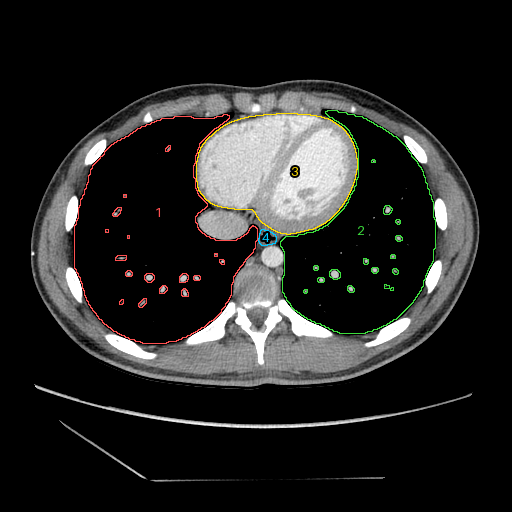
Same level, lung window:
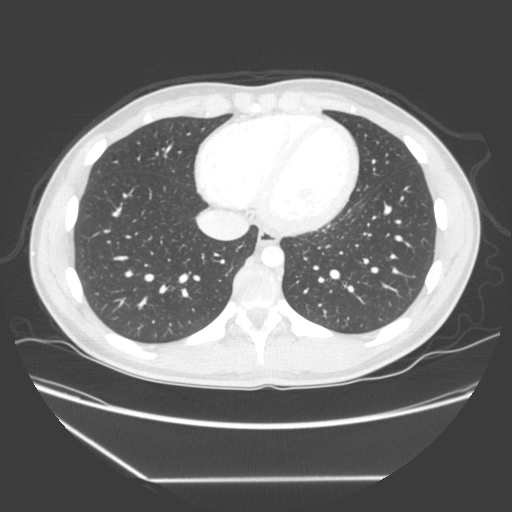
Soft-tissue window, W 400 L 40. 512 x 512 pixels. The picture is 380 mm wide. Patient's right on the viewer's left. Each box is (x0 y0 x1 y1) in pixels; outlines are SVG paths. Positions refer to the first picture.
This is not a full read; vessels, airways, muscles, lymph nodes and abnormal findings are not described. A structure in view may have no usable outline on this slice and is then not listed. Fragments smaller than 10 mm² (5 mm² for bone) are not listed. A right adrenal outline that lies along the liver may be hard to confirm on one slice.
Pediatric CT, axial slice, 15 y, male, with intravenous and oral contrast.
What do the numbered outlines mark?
1: right lung
2: left lung
3: heart
4: esophagus
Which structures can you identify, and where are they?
Right lung: outline M223 114L229 118L199 144L195 156V187L207 203L195 221L203 233L216 240H235L253 225L257 228L255 248L233 277L231 295L225 306L204 327L166 343H142L129 339L98 318L86 300L74 268V225L90 169L111 144L141 126L174 116L213 118Z with a hole M147 273L154 276L150 282L144 278Z with a hole M183 273L188 278L180 282L179 277Z
Heart: outline M276 113L310 114L332 120L351 138L357 158L353 185L339 210L313 229L290 234L271 229L251 209L210 203L198 190L196 181L198 152L216 130L240 118Z
Spinal canal: (247 307 267 324)
Esophagus: (258 229 276 245)
Left lung: outline M327 110L362 116L396 136L421 167L433 201L435 248L421 290L396 319L365 333H339L315 323L294 310L282 292L284 252L280 241L285 236L312 232L326 225L348 201L358 176L356 144L349 131L325 113Z with a hole M386 205L392 209L388 214L383 212Z with a hole M332 269L340 273L338 278L329 275Z
Skeleton: (65 196 77 230); (66 268 81 301); outline M102 140L105 141V147L103 151L94 161L87 164L85 162V158L88 152L98 142Z; outline M110 334L125 338L133 342L143 351L155 355L152 358L146 359L139 358L119 350L107 340L106 336Z; (144 113 151 121); outline M280 300H284L298 315L326 329L330 334L325 337L297 335L292 330L290 319L279 310L277 313L281 319L275 323L266 336L263 348V363H259L253 340L235 321L237 317L236 310L226 320L223 326L224 333L221 337L195 344L188 341L192 335L213 322L231 302L236 308H241L245 311L251 323L249 328L252 331L263 333L266 328L264 322L270 308L276 306Z; (252 106 259 111); outline M402 318H407L409 320L407 327L403 331L387 341L377 345H366L368 342L373 341L383 328Z; outline M405 136L411 138L425 152L427 159L425 162L419 161L412 153L406 144L404 139Z; (426 261 441 292); (434 199 447 229)
Outer skin contour: outline M291 80L340 82L386 100L424 126L461 170L475 200L479 235L467 280L445 319L416 347L372 371L334 383L307 386L266 385L238 389L155 381L115 369L85 351L60 326L44 303L34 281L30 259L32 230L38 208L66 155L110 116L154 92L188 84L267 86Z